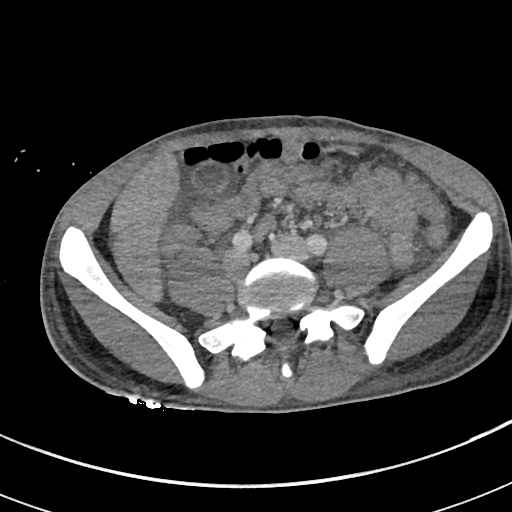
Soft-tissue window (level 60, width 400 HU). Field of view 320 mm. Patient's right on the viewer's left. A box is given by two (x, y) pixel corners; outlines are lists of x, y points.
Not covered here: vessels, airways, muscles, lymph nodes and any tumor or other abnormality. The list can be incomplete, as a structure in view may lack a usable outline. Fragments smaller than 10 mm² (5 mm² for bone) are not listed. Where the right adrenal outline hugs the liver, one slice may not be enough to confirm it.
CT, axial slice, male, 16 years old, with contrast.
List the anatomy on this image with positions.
Liver: outline (164, 151) (175, 157) (179, 187) (157, 238) (162, 293) (158, 301) (152, 301) (136, 292) (121, 275) (112, 251) (110, 219) (125, 185) (153, 156)
Gallbladder: outline (205, 162) (214, 162) (221, 164) (227, 171) (227, 183) (224, 189) (214, 195) (207, 196) (201, 194) (194, 187) (191, 181) (191, 177) (195, 169) (200, 164)
Small intestine: outline (266, 213) (269, 213) (274, 217) (276, 223) (275, 229) (273, 231) (266, 233) (262, 240) (258, 244) (254, 245) (251, 239) (252, 230) (257, 222); outline (359, 162) (364, 162) (371, 170) (384, 167) (403, 177) (417, 214) (412, 262) (405, 269) (392, 267) (383, 234) (370, 224) (372, 216) (351, 216) (347, 208) (327, 208) (324, 201) (319, 201) (313, 208) (304, 208) (286, 195) (265, 197) (260, 191) (260, 183) (268, 178) (289, 185) (317, 179) (346, 184)
Large intestine: outline (262, 136) (299, 142) (317, 141) (335, 163) (326, 174) (297, 182) (288, 182) (273, 175) (261, 179) (257, 185) (259, 209) (244, 221) (234, 221) (219, 238) (206, 237) (191, 245) (179, 241) (166, 242) (164, 233) (169, 224) (184, 222) (196, 225) (188, 216) (193, 204) (203, 200) (226, 202) (239, 193) (241, 184) (245, 182) (243, 175) (235, 173) (229, 164) (222, 161) (207, 159) (188, 168) (180, 161) (181, 150) (234, 139) (250, 142); outline (406, 172) (414, 172) (431, 184) (441, 196) (447, 208) (451, 222) (451, 230) (445, 243) (438, 249) (431, 248) (424, 238) (424, 230) (430, 224) (430, 221) (418, 212) (414, 196) (405, 177)
Bones: outline (70, 227) (81, 231) (101, 270) (125, 300) (175, 330) (188, 341) (203, 372) (203, 380) (197, 387) (191, 388) (186, 385) (177, 366) (146, 329) (64, 270) (59, 252) (61, 240); outline (248, 306) (269, 310) (268, 315) (253, 322) (255, 326) (265, 332) (263, 338) (265, 347) (260, 352) (244, 360) (232, 354) (234, 347) (233, 343) (214, 353) (200, 343) (198, 338) (202, 334) (235, 320) (246, 320) (250, 316) (247, 309); outline (280, 257) (292, 259) (301, 264) (311, 273) (313, 277) (310, 279) (302, 275) (274, 272) (269, 275) (257, 278) (247, 285) (245, 283) (248, 274) (258, 264) (267, 259); (282, 364)-(291, 376); (291, 303)-(303, 309); outline (341, 306) (352, 306) (357, 308) (363, 312) (363, 315) (360, 320) (349, 329) (346, 329) (334, 320) (331, 320) (329, 322) (329, 326) (333, 334) (328, 339) (315, 339) (307, 343) (305, 340) (308, 334) (308, 329) (305, 328) (302, 330) (300, 328) (301, 319) (316, 309) (329, 311); outline (480, 212) (485, 212) (492, 224) (492, 237) (488, 248) (432, 293) (402, 324) (383, 360) (372, 363) (365, 344) (380, 312) (434, 274) (453, 253) (465, 231)
Skin surface: outline (283, 114) (333, 116) (398, 132) (446, 150) (478, 170) (497, 192) (510, 220) (510, 331) (478, 365) (449, 381) (388, 397) (285, 413) (232, 413) (161, 405) (153, 399) (140, 400) (115, 393) (80, 377) (53, 348) (40, 307) (44, 248) (52, 224) (65, 203) (95, 174) (158, 136) (214, 120)